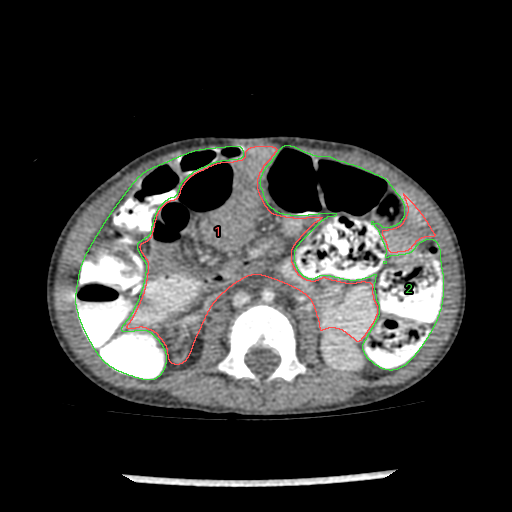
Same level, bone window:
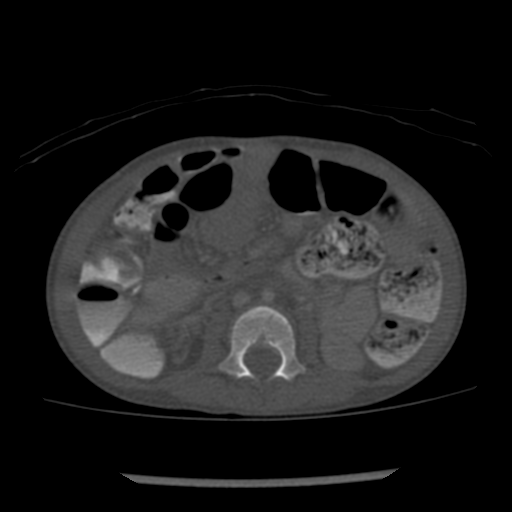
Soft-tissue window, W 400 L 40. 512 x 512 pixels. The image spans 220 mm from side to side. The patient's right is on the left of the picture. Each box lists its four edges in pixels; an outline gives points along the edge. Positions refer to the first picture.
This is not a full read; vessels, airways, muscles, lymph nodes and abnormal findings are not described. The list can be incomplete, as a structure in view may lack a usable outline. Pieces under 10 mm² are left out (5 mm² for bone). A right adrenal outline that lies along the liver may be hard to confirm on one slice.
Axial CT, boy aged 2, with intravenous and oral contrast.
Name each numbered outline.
1: small intestine
2: large intestine
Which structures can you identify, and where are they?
Small intestine: outline (254, 146) (277, 149) (257, 179) (259, 194) (267, 208) (286, 217) (322, 217) (291, 250) (291, 261) (297, 273) (311, 281) (325, 277) (346, 283) (370, 282) (377, 314) (359, 341) (338, 328) (320, 330) (314, 306) (304, 293) (276, 279) (252, 274) (234, 283) (216, 299) (186, 360) (179, 364) (171, 363) (166, 346) (155, 332) (141, 326) (126, 327) (140, 302) (147, 279) (148, 262) (139, 246) (151, 236) (160, 208) (178, 196) (191, 175) (216, 163) (241, 160) (245, 151); outline (403, 193) (420, 211) (435, 235) (420, 238) (408, 250) (390, 252) (382, 235) (382, 230) (392, 229) (399, 226) (406, 217) (408, 207)
Large intestine: outline (225, 146) (240, 146) (243, 156) (211, 163) (190, 174) (179, 186) (177, 194) (158, 208) (150, 234) (137, 244) (146, 263) (145, 278) (133, 312) (121, 329) (151, 332) (165, 350) (165, 367) (154, 379) (142, 379) (118, 371) (97, 354) (78, 317) (75, 293) (84, 256) (113, 208) (143, 172) (194, 150); outline (284, 145) (359, 166) (389, 182) (403, 201) (404, 216) (390, 227) (374, 224) (384, 243) (386, 257) (408, 253) (425, 239) (437, 242) (443, 273) (441, 309) (428, 337) (405, 365) (392, 370) (381, 368) (369, 360) (362, 349) (379, 314) (374, 290) (375, 274) (356, 280) (329, 275) (311, 279) (298, 271) (294, 262) (296, 246) (321, 220) (336, 214) (283, 214) (267, 204) (260, 187) (260, 177)
Left kidney: outline (327, 330) (337, 330) (341, 332) (358, 346) (364, 356) (364, 361) (361, 367) (353, 371) (345, 372) (331, 367) (326, 362) (320, 347) (320, 339) (321, 335)
Bones: outline (259, 305) (277, 310) (291, 326) (295, 357) (305, 369) (290, 380) (282, 377) (271, 378) (281, 363) (281, 356) (275, 348) (267, 344) (262, 346) (253, 344) (244, 354) (243, 362) (253, 374) (252, 378) (238, 378) (219, 368) (219, 365) (230, 353) (232, 327) (235, 321) (250, 308)
Skin surface: outline (246, 138) (317, 140) (359, 148) (406, 174) (441, 209) (461, 252) (465, 303) (451, 346) (414, 385) (376, 403) (309, 417) (180, 411) (140, 405) (109, 393) (91, 381) (64, 352) (50, 320) (46, 284) (52, 253) (74, 211) (121, 168) (159, 148) (180, 142)